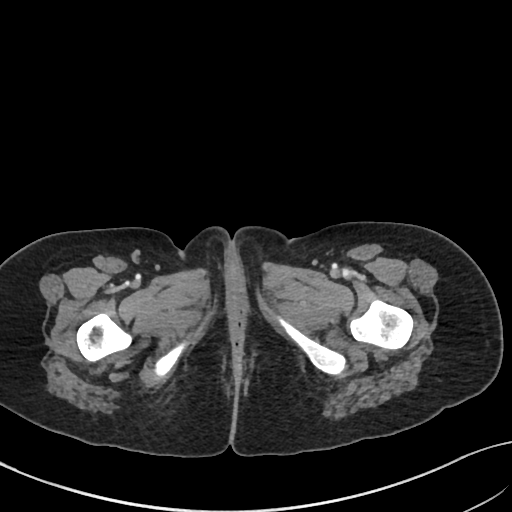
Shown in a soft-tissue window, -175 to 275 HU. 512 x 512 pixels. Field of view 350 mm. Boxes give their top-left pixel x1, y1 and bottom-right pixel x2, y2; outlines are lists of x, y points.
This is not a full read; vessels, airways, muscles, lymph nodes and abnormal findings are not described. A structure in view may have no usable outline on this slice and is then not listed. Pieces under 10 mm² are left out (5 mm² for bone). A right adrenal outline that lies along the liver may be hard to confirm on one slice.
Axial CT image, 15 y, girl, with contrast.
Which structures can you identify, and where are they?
Right proximal femur: x1=76 y1=314 x2=130 y2=361. Left proximal femur at x1=350 y1=300 x2=413 y2=348. The other bones are at outline [181, 345, 182, 348, 171, 367, 164, 374, 159, 375, 156, 372, 157, 362, 172, 350]; outline [280, 320, 283, 320, 307, 338, 341, 355, 345, 361, 343, 368, 338, 373, 329, 373, 317, 367, 304, 349, 287, 332]. Outer skin contour at outline [346, 222, 397, 222, 421, 226, 445, 236, 472, 258, 495, 296, 503, 330, 499, 369, 482, 391, 410, 429, 334, 449, 291, 455, 243, 455, 224, 451, 205, 457, 175, 457, 90, 445, 43, 429, 0, 406, 0, 263, 24, 246, 51, 234, 98, 228, 148, 228, 184, 244, 211, 227, 237, 230, 261, 226, 297, 237].